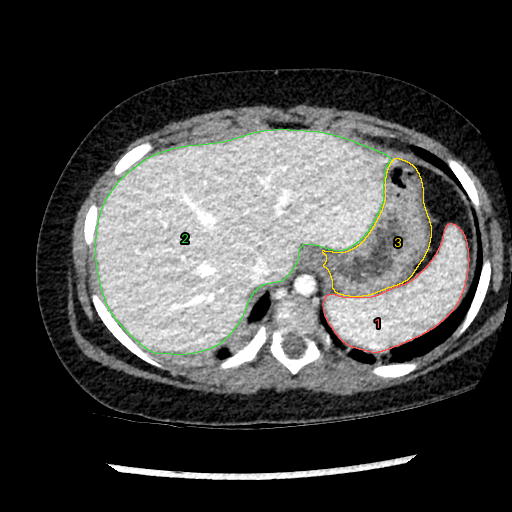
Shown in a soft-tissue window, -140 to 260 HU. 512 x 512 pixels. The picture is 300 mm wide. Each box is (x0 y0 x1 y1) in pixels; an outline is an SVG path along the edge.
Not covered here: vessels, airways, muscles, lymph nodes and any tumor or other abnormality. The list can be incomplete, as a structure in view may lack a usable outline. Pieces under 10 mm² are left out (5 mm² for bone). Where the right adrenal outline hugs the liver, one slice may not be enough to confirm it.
Axial CT image, female, 6 years old, IV contrast given.
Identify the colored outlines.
1: spleen
2: liver
3: stomach
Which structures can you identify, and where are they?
- Liver: outline M274 129L333 134L389 156L384 174L383 201L373 223L365 235L347 249L333 250L304 244L287 277L259 287L249 299L236 327L214 347L187 354L148 350L114 318L100 287L95 238L105 199L128 171L154 154Z; area 151.4 cm²
- Vertebral canal: outline M290 332H297L301 334L307 342V348L305 353L301 357H288L281 346V341L283 337Z
- Esophagus: outline M312 250L322 254L324 260L315 268L305 270L302 268L300 264V258L302 255Z; area 1.3 cm²
- Stomach: outline M394 158L412 164L421 178L423 202L431 225L428 249L412 275L402 283L362 296L337 293L332 288L328 270L323 266L326 256L322 250L344 252L365 238L382 209L386 172Z; area 27.1 cm²
- Spleen: outline M449 223L463 232L469 258L465 285L454 309L428 331L382 351L371 352L343 342L324 315L325 296L370 297L410 281L432 259Z; area 29.7 cm²
- Left lung: outline M472 287L473 290L470 301L457 326L442 341L434 345L424 353H418L415 340L425 336L430 332H433L450 318L462 305V303L470 293Z; outline M417 149H421L428 152L439 159L445 165L447 171L419 155L416 152Z; area 3.8 cm²
- Bone: outline M93 206L97 209V218L93 233V239L91 242L88 243L84 236V222L86 214L89 209Z; outline M95 297H97L105 306L122 331L153 361V363L143 359L131 351L109 330L96 310L94 304Z; outline M143 144L149 146L148 150L125 170L120 173H116L115 168L118 162L133 148Z; outline M261 328H264L265 330V340L256 352L254 357L248 361H245L232 367H224L223 364L228 359L243 349L253 339Z; outline M281 330L283 331L281 334V347L284 354L289 359L295 360L301 358L304 355L309 342H312L315 345L319 352V356L313 361L302 366L296 372L293 373L290 371L274 356L271 350L273 335L275 332Z; (279 307 289 317); outline M398 364H411L413 365V368L407 373L396 377H384L375 372V369L380 366H390Z; outline M451 162H456L460 165L473 182L477 191V203H475L471 199L452 170L450 166Z; outline M485 264L489 265V282L487 289L475 316L469 324L464 327V323L474 299L482 269Z
- Body surface (skin): outline M283 68L350 69L402 80L450 105L480 135L510 213L511 239L510 298L481 375L466 391L439 401L370 417L310 425L196 427L159 423L102 405L71 376L59 359L38 304V235L62 171L93 127L114 107L138 92L198 74Z